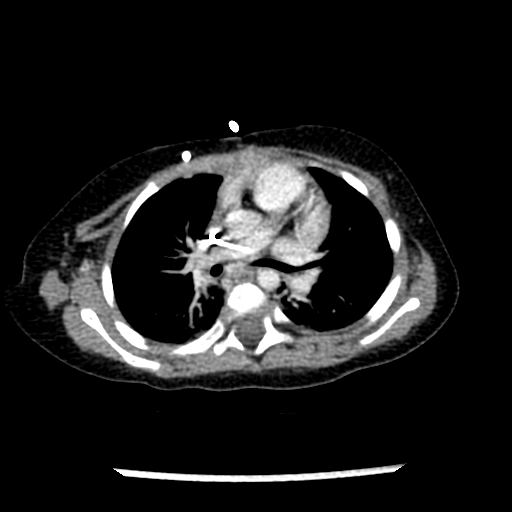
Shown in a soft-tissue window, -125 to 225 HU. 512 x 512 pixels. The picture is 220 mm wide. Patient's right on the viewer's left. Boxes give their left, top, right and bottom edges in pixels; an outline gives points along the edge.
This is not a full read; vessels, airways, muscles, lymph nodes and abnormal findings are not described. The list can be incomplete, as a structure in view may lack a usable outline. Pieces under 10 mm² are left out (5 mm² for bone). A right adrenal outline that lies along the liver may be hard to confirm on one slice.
Axial CT, girl, younger than 2 years, with intravenous and oral contrast.
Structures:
[{"structure": "vertebral canal", "location": ["left=234, top=315, right=264, bottom=343"]},
{"structure": "right lung", "location": ["outline (201, 174) (216, 176) (219, 183) (202, 236) (186, 240) (187, 250) (183, 254) (185, 260) (180, 272) (192, 287) (187, 325) (177, 340) (155, 339) (137, 330) (122, 313) (112, 280) (114, 258) (134, 215) (151, 196) (176, 180)", "left=196, top=296, right=221, bottom=323"]},
{"structure": "left lung", "location": ["outline (314, 170) (339, 178) (371, 204) (381, 219) (391, 254) (391, 271) (378, 297) (359, 317) (339, 326) (317, 323) (306, 317) (313, 306) (312, 291) (332, 261) (333, 254) (333, 250) (325, 245) (332, 226) (333, 205) (315, 178)"]},
{"structure": "esophagus", "location": ["left=234, top=270, right=253, bottom=282"]},
{"structure": "bone", "location": ["outline (83, 309) (90, 309) (95, 313) (108, 336) (122, 349) (139, 358) (156, 362) (159, 364) (159, 366) (156, 369) (154, 369) (151, 367) (133, 365) (126, 361) (121, 354) (97, 330) (82, 319) (81, 311)", "left=102, top=266, right=112, bottom=305", "left=115, top=321, right=146, bottom=349", "outline (151, 182) (157, 187) (157, 190) (149, 195) (139, 205) (126, 223) (126, 216) (132, 204)", "outline (218, 321) (222, 326) (221, 334) (206, 349) (203, 351) (185, 354) (174, 352) (180, 347) (197, 340) (208, 332)", "left=214, top=331, right=243, bottom=354", "left=228, top=283, right=263, bottom=313", "left=256, top=317, right=287, bottom=353", "left=275, top=308, right=286, bottom=319", "left=346, top=176, right=365, bottom=192", "outline (411, 298) (416, 298) (418, 300) (419, 304) (417, 307) (405, 311) (389, 327) (370, 342) (364, 344) (361, 342) (367, 336) (376, 332) (382, 327)", "outline (397, 276) (399, 276) (400, 282) (395, 296) (386, 310) (379, 317) (372, 320) (368, 315) (370, 310) (380, 298) (386, 288)", "left=386, top=220, right=400, bottom=250"]},
{"structure": "body surface (skin)", "location": ["outline (304, 125) (350, 132) (380, 148) (411, 185) (453, 265) (457, 292) (449, 313) (427, 336) (402, 353) (299, 385) (212, 387) (196, 384) (179, 389) (161, 389) (145, 383) (105, 379) (81, 371) (32, 340) (10, 315) (5, 290) (22, 276) (24, 257) (31, 241) (85, 184) (103, 170) (139, 152) (168, 144) (236, 138)"]}]